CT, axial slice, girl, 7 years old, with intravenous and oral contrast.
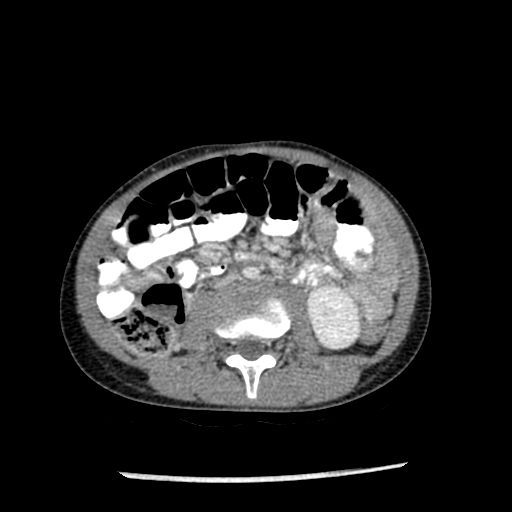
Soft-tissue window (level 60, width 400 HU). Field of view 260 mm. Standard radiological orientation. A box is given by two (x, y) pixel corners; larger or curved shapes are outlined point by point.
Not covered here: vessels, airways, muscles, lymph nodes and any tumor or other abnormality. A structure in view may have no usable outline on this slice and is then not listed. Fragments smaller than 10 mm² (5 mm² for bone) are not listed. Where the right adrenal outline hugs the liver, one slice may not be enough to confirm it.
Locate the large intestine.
Outline (132, 305) (139, 306) (167, 320) (173, 326) (179, 349) (170, 349) (157, 357) (140, 357) (129, 353) (121, 347) (112, 335) (108, 322); outline (366, 325) (376, 325) (385, 330) (384, 335) (378, 342) (373, 344) (366, 344) (361, 341) (361, 331) (362, 328).
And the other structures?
Small intestine: outline (241, 151) (262, 152) (328, 166) (374, 202) (391, 230) (399, 262) (397, 300) (386, 323) (365, 323) (354, 298) (339, 285) (325, 284) (303, 289) (276, 279) (267, 269) (256, 264) (238, 265) (185, 291) (186, 322) (181, 329) (137, 303) (111, 317) (102, 315) (95, 299) (97, 260) (112, 224) (132, 195) (166, 172) (205, 157)
Left kidney: outline (321, 286) (336, 286) (343, 289) (353, 299) (357, 308) (359, 316) (357, 339) (352, 345) (343, 349) (332, 350) (324, 347) (319, 343) (312, 330) (307, 308) (307, 295)
Skeleton: outline (271, 301) (278, 301) (280, 303) (290, 321) (289, 327) (278, 337) (261, 337) (252, 333) (246, 333) (237, 337) (223, 337) (217, 333) (216, 330) (218, 328) (221, 330) (227, 329) (230, 326) (233, 326) (235, 322) (248, 317) (270, 316) (273, 313) (269, 310) (270, 308) (268, 303); outline (234, 354) (239, 354) (244, 359) (249, 361) (256, 360) (264, 354) (268, 354) (272, 356) (275, 360) (275, 364) (272, 367) (265, 368) (261, 371) (258, 379) (257, 388) (255, 391) (256, 396) (254, 398) (250, 398) (247, 395) (246, 383) (242, 372) (237, 367) (228, 365) (226, 363) (226, 359)
Outer skin contour: outline (268, 141) (308, 144) (350, 163) (383, 185) (410, 217) (423, 244) (431, 282) (429, 321) (412, 360) (392, 380) (363, 397) (336, 407) (301, 413) (173, 409) (122, 397) (96, 383) (72, 357) (60, 324) (60, 290) (64, 271) (72, 248) (89, 219) (121, 186) (168, 156) (192, 148) (249, 146)